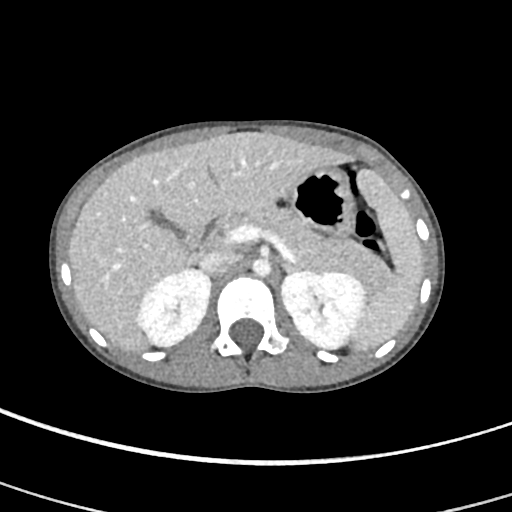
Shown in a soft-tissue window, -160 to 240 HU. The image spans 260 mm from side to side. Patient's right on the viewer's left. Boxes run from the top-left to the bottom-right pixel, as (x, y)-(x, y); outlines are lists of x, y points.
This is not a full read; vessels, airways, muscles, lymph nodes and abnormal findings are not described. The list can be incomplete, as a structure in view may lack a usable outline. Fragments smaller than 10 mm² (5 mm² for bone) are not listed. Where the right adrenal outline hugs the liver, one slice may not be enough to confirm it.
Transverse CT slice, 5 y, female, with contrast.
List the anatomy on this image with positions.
- Spinal canal: (230, 319)-(262, 345)
- Liver: outline (234, 133) (280, 136) (348, 154) (354, 159) (309, 171) (280, 192) (268, 207) (219, 214) (194, 231) (187, 230) (160, 208) (151, 207) (146, 213) (150, 223) (170, 233) (189, 256) (199, 258) (193, 265) (167, 273) (142, 294) (133, 323) (145, 337) (147, 347) (129, 350) (116, 345) (86, 317) (76, 298) (68, 246) (82, 209) (94, 191) (132, 159) (156, 150); about 64.4 cm² on this slice
- Gallbladder: outline (154, 208) (161, 211) (171, 220) (181, 226) (185, 231) (185, 237) (179, 238) (171, 231) (156, 226) (148, 216) (148, 212); about 1.4 cm² on this slice
- Spleen: outline (363, 169) (375, 172) (403, 204) (419, 242) (421, 281) (415, 304) (395, 334) (380, 345) (355, 350) (352, 348) (352, 339) (366, 309) (390, 292) (398, 282) (378, 213) (369, 206) (357, 182) (357, 175); about 15.4 cm² on this slice
- Stomach: outline (324, 169) (338, 169) (347, 178) (355, 205) (353, 230) (348, 235) (332, 235) (323, 229) (308, 225) (290, 211) (273, 206) (277, 197) (307, 175); about 9.5 cm² on this slice
- Pancreas: outline (262, 210) (286, 212) (318, 236) (345, 239) (358, 244) (389, 268) (395, 278) (394, 284) (388, 291) (369, 301) (365, 285) (354, 275) (337, 270) (302, 268) (291, 247) (272, 230) (251, 222) (225, 230) (216, 221) (224, 216); about 12.8 cm² on this slice
- Duodenum: outline (216, 217) (214, 222) (224, 233) (221, 244) (217, 248) (206, 253) (198, 255) (190, 254) (184, 246) (183, 240) (188, 236) (190, 232) (200, 232) (208, 222); about 2.4 cm² on this slice
- Large intestine: outline (350, 169) (355, 171) (355, 183) (363, 201) (376, 215) (376, 220) (387, 248) (391, 264) (387, 263) (375, 252) (361, 244) (356, 236) (355, 229) (357, 219) (357, 204) (347, 175) (347, 172); about 3.6 cm² on this slice
- Right kidney: outline (187, 269) (200, 270) (210, 279) (209, 298) (203, 319) (197, 328) (181, 341) (165, 347) (152, 345) (135, 320) (140, 302) (162, 279); about 10.9 cm² on this slice
- Left kidney: outline (300, 271) (342, 273) (355, 278) (363, 286) (363, 310) (353, 333) (344, 345) (335, 349) (318, 347) (306, 339) (294, 325) (282, 301) (281, 285) (286, 276); about 13.2 cm² on this slice
- Skeleton: (61, 264)-(70, 284); (90, 329)-(106, 345); (143, 352)-(164, 361); outline (238, 278) (260, 281) (268, 289) (273, 304) (275, 326) (278, 333) (287, 339) (282, 351) (273, 354) (258, 348) (264, 334) (264, 328) (252, 317) (241, 317) (228, 328) (228, 335) (239, 348) (240, 353) (224, 356) (216, 346) (213, 347) (221, 331) (218, 315) (220, 294) (230, 282); (318, 350)-(337, 362); (375, 340)-(394, 357); (416, 219)-(428, 239); (420, 279)-(430, 302)
- Outer skin contour: outline (217, 120) (302, 120) (342, 127) (378, 143) (418, 184) (441, 231) (443, 285) (426, 329) (392, 366) (359, 383) (326, 392) (298, 393) (257, 387) (211, 392) (171, 391) (117, 372) (96, 358) (72, 332) (56, 302) (49, 265) (52, 223) (69, 189) (102, 158) (138, 138) (181, 124)